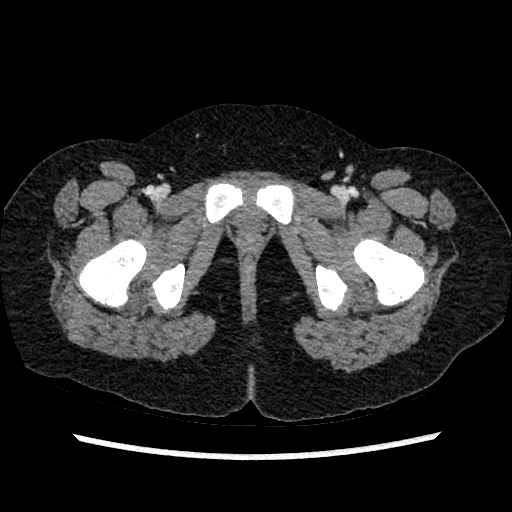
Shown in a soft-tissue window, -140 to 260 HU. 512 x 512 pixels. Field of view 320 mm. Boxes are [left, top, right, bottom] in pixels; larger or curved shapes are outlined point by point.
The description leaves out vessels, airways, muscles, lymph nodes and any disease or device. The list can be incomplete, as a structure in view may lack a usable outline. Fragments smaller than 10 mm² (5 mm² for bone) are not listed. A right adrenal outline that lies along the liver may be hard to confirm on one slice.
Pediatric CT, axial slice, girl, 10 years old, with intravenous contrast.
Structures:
- Upper right femur: outline 132,239 137,240 144,246 146,256 142,266 127,286 128,300 118,307 96,301 81,288 78,282 80,271 90,260 115,245; area 11.6 cm²
- Bladder: [232, 205, 266, 231]; area 2.8 cm²
- Upper left femur: outline 364,239 375,240 410,257 423,269 425,277 422,284 402,303 387,307 378,301 376,283 354,258 355,246; area 11.6 cm²
- Remaining bones: [152, 264, 184, 309]; [206, 183, 242, 222]; [256, 185, 293, 224]; [315, 265, 346, 310]
- Body surface (skin): outline 226,103 280,104 302,108 374,146 420,148 440,154 463,168 484,190 510,227 510,297 498,325 458,355 445,372 425,389 382,407 307,421 278,421 252,407 215,418 167,413 31,369 20,353 1,297 1,214 16,189 44,159 62,148 95,139 138,140 194,110